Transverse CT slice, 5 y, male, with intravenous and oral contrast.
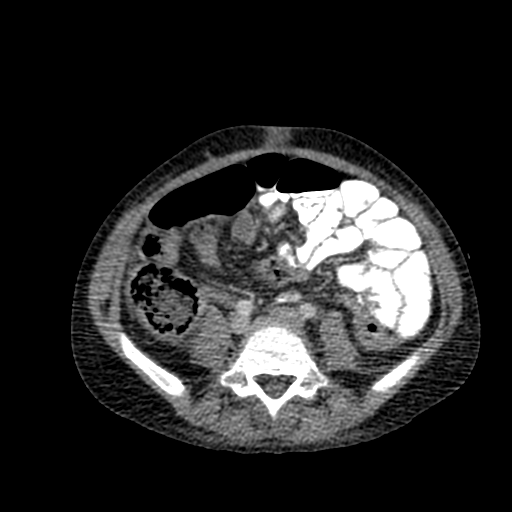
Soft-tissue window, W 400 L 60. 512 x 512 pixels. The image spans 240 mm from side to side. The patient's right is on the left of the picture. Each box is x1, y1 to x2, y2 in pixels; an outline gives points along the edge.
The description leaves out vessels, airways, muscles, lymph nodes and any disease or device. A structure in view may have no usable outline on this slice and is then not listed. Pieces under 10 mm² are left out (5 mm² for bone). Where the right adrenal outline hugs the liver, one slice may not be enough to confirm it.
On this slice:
Small intestine: x1=136 y1=229 x2=183 y2=264; outline [348, 179, 363, 180, 382, 190, 406, 213, 421, 237, 431, 266, 433, 308, 427, 326, 414, 339, 407, 339, 360, 300, 333, 287, 295, 261, 279, 254, 244, 257, 230, 243, 231, 222, 250, 207, 258, 187, 264, 190, 272, 188, 285, 195, 322, 194, 337, 190]
Large intestine: outline [144, 262, 171, 266, 192, 277, 199, 284, 203, 299, 201, 316, 195, 328, 179, 341, 163, 341, 148, 334, 135, 323, 126, 309, 126, 283, 133, 271]; outline [265, 152, 296, 154, 323, 162, 339, 171, 341, 182, 331, 189, 296, 193, 278, 191, 272, 185, 262, 187, 256, 184, 253, 197, 236, 213, 207, 213, 179, 229, 164, 229, 149, 220, 151, 207, 171, 190]; x1=189 y1=219 x2=225 y2=274; x1=250 y1=256 x2=308 y2=288; x1=352 y1=312 x2=401 y2=354
Skeleton: outline [122, 334, 144, 356, 180, 381, 183, 386, 183, 390, 179, 395, 168, 393, 161, 388, 141, 368, 126, 356, 122, 348, 120, 337]; outline [268, 327, 284, 328, 299, 338, 306, 353, 326, 380, 326, 384, 310, 397, 296, 394, 287, 399, 274, 415, 255, 394, 239, 396, 221, 382, 221, 377, 232, 368, 248, 340, 255, 332] with a hole [259, 373, 291, 374, 296, 380, 280, 398, 272, 399, 252, 379]; outline [412, 356, 417, 357, 415, 363, 393, 385, 389, 386, 383, 391, 376, 390, 373, 388, 375, 384, 384, 376]
Outer skin contour: outline [238, 125, 309, 126, 342, 132, 392, 161, 432, 201, 467, 259, 480, 325, 475, 363, 464, 382, 446, 399, 406, 425, 356, 445, 301, 453, 236, 453, 191, 445, 151, 431, 111, 411, 90, 392, 74, 361, 70, 322, 78, 271, 94, 235, 115, 205, 151, 171, 199, 138]